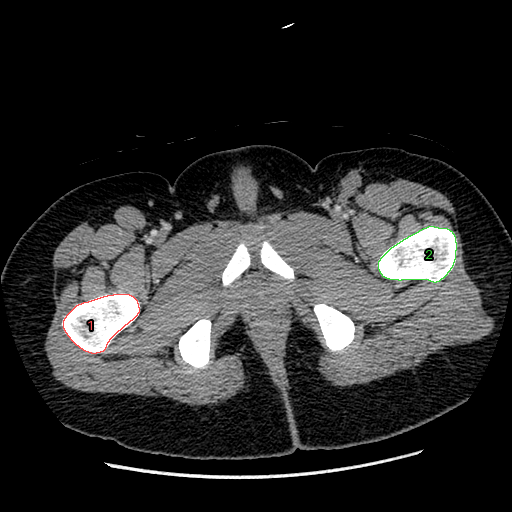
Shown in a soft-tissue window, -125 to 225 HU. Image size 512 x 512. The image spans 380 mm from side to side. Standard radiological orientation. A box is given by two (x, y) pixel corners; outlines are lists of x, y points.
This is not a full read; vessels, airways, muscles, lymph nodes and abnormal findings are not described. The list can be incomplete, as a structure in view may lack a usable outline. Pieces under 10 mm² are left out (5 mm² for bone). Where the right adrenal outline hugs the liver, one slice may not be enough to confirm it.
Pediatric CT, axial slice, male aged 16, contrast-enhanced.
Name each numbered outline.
1: right proximal femur
2: left proximal femur
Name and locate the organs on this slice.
[{"structure": "right proximal femur", "location": ["outline (113, 294) (133, 296) (137, 300) (139, 312) (109, 340) (103, 351) (91, 353) (83, 350) (65, 332) (63, 328) (64, 318) (78, 304)"], "area": "16.5 cm²"},
{"structure": "left proximal femur", "location": ["outline (428, 226) (447, 228) (455, 236) (455, 259) (447, 274) (436, 282) (427, 279) (398, 280) (382, 276) (378, 269) (380, 258) (391, 247)"], "area": "18.1 cm²"},
{"structure": "other bones", "location": ["(179, 320)-(210, 367)", "outline (240, 245) (243, 245) (249, 255) (249, 264) (230, 282) (225, 283) (222, 280) (222, 274)", "outline (264, 243) (267, 243) (292, 269) (293, 275) (291, 277) (285, 277) (273, 271) (262, 262) (262, 247)", "(314, 304)-(354, 350)"]},
{"structure": "skin surface", "location": ["outline (259, 144) (282, 148) (308, 162) (317, 162) (341, 152) (398, 148) (446, 162) (477, 187) (510, 233) (511, 272) (510, 293) (499, 332) (475, 386) (453, 411) (395, 437) (356, 447) (298, 451) (267, 459) (199, 461) (151, 455) (74, 431) (62, 422) (41, 394) (12, 332) (1, 292) (1, 270) (13, 248) (50, 205) (78, 186) (129, 172) (150, 172) (174, 178) (208, 154)"]}]